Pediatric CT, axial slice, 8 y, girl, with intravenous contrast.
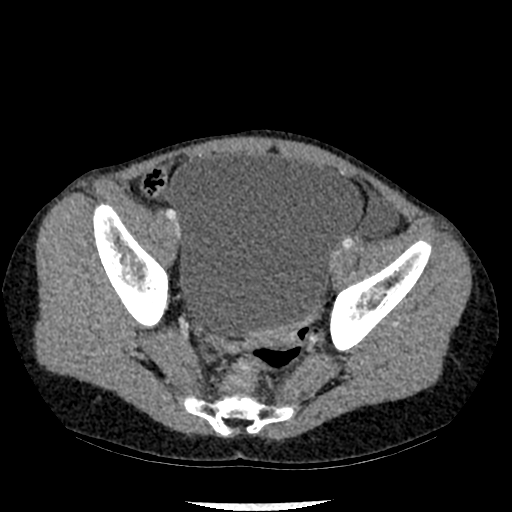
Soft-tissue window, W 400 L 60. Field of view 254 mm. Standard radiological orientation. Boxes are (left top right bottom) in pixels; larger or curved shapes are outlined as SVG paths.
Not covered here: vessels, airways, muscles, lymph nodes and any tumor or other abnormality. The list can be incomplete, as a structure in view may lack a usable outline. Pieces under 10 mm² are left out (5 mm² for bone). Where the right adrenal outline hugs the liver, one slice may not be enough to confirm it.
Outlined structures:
| Organ or tissue | Where |
|---|---|
| Large bowel | (138 164 168 199); outline M304 322L309 324L310 329L302 354L291 366L279 371H269L256 366L240 351H220L210 346L203 335L205 333L230 339L241 338L288 328Z; (360 190 400 237) |
| Bladder | outline M232 151L281 154L325 164L357 187L363 199V210L358 224L338 243L329 258L321 302L312 315L275 329L223 336L196 326L186 311L180 277L183 232L178 211L170 198L169 184L174 171L187 160L204 154Z |
| Rectum | (219 357 262 394) |
| Bone | outline M102 204L108 205L116 213L130 235L167 276L166 304L160 318L152 325L140 323L128 311L105 272L95 242L93 223L95 210Z; outline M235 396L238 399L247 397L258 404L263 405L264 407H262L256 414L260 420L278 418L279 415L276 410L280 408L289 407L293 411L287 419L267 423L258 431L251 433L247 428L254 423V420L248 419L244 416H238L237 415L242 416L244 414L240 410H231L227 417H221L222 422L230 431L228 434L224 435L216 431L205 418L189 412L184 405V402L188 398H194L198 401H202L204 403L199 407V411L214 418L219 410L213 406L225 398Z; outline M420 240L430 246V253L422 272L409 291L355 345L345 350L338 349L330 332L331 314L338 294L375 275Z |
| Body surface (skin) | outline M245 130L292 132L343 150L443 215L479 258L496 299L497 335L469 395L440 428L386 451L335 462L286 465L185 461L132 451L82 435L67 426L42 395L20 353L1 299V276L19 239L36 214L87 172L179 142Z |